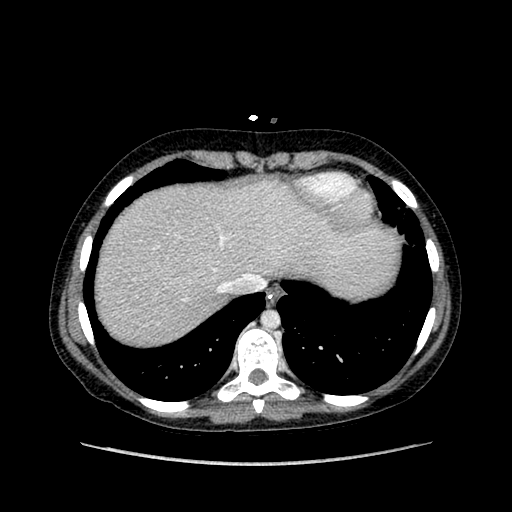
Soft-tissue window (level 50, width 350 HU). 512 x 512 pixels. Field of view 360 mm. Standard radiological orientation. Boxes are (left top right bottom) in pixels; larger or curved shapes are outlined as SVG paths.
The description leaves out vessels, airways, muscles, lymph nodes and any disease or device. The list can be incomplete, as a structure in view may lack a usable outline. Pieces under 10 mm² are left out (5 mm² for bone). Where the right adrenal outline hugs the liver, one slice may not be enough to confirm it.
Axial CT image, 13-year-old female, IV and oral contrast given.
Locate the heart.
Outline M320 169L342 170L364 180L377 203L376 219L363 227H351L327 219L308 207L294 192L292 181L301 174Z.
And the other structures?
Spinal canal: (249 369 267 384)
Right lung: outline M176 159L220 170L223 176L220 179L174 181L154 187L135 197L118 212L97 252L92 288L97 320L119 344L135 349H153L186 336L237 298L259 292L264 294L265 303L238 334L229 364L214 384L188 399L164 401L135 391L105 363L96 344L83 288L92 244L102 219L115 201L137 181Z
Left lung: outline M370 177L382 181L402 202L395 207L397 211L404 215L409 210L417 219L423 235L421 247L427 256L431 274V297L413 348L392 376L360 393H328L306 383L288 363L282 343L287 330L282 324L278 302L288 294L282 285L284 282L307 284L348 306L381 299L397 286L404 249L416 244L409 241L396 224L384 219Z with a hole M336 353L344 359L342 363L335 357Z
Esophagus: (265 286 279 304)
Liver: outline M265 179L285 182L305 208L330 226L348 231L377 228L391 233L398 244V262L390 283L375 295L347 301L304 279L266 278L244 271L227 281L229 300L176 339L156 346L131 347L114 338L96 310L94 279L102 241L118 215L138 197L165 186L227 187Z
Skeleton: outline M81 303L85 307L87 317L89 320L92 333L91 342L85 336L79 321L78 306Z; outline M88 236L92 240L91 249L87 263L85 267L81 269L79 266L81 249L85 239Z; outline M128 177L131 178L130 184L111 203L106 204V198L109 193L116 185Z; (141 399 186 412); outline M251 329L263 330L274 341L278 362L275 373L278 377L292 382L297 387L299 393L294 399H287L274 391L259 395L243 391L229 401H223L218 397L219 391L239 375L237 345L240 338Z with a hole M258 367L267 373L269 379L257 386L248 380V375L254 368Z; (252 399 264 412); (326 395 365 406); outline M394 181L399 182L411 192L416 203L414 207L408 205L398 195L393 187Z; outline M432 308L435 310L434 322L427 339L417 352L416 350L418 346V338L428 312Z; (426 240 438 270)
Outer skin contour: outline M188 128L341 130L378 144L413 175L447 226L461 279V309L455 337L439 368L415 394L379 413L334 425L262 432H199L148 423L95 398L83 387L59 357L48 321L54 270L66 234L86 198L118 161L156 136Z